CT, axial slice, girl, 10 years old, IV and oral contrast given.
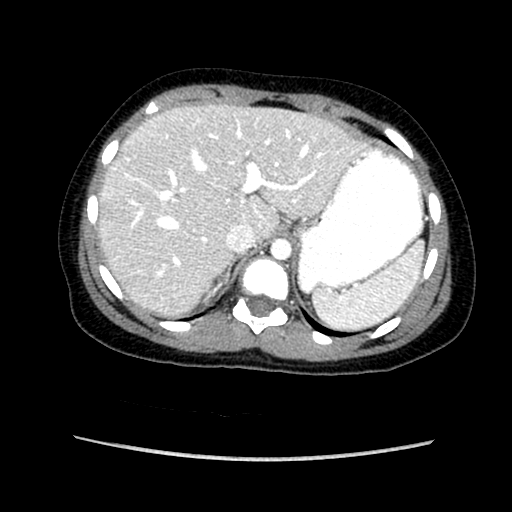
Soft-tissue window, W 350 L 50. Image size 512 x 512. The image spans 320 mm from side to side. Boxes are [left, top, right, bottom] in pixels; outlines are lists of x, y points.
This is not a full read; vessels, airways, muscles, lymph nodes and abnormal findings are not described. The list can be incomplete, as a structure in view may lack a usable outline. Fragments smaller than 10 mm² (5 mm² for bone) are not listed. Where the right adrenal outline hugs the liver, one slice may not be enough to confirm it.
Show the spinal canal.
At [248, 294, 273, 315].
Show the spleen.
Outline 420,238 424,242 424,248 417,280 405,300 388,317 358,330 337,329 319,317 312,302 316,288 325,287 342,293 357,286 392,264.
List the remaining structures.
- Liver: outline 198,105 267,107 309,114 331,122 366,145 346,163 325,202 315,213 297,217 278,210 278,222 267,236 236,253 187,310 169,316 140,305 113,275 100,237 101,199 112,162 137,127 162,112
- Stomach: outline 369,147 392,153 415,175 423,202 421,232 395,259 365,279 344,287 319,284 306,293 297,281 300,244 294,228 324,208 345,169
- Right adrenal gland: outline 233,259 234,262 230,267 227,281 224,284 223,283 225,275
- Bones: [87, 196, 98, 223]; outline 100,266 105,267 115,280 122,295 120,298 112,292 103,280 99,270; [102, 140, 118, 164]; [146, 102, 157, 113]; [160, 321, 190, 332]; outline 240,299 244,301 250,314 253,316 266,317 277,308 280,308 286,315 287,319 284,323 280,325 269,325 259,333 255,333 245,322 240,321 233,314 233,308; [243, 259, 287, 299]; [312, 331, 331, 344]; outline 398,317 400,320 393,329 377,337 371,336 382,324; outline 387,129 396,132 404,139 412,151 412,157 408,156 390,139 385,132; outline 432,249 435,249 437,251 437,258 431,273 427,278 425,278 423,271 428,255; [428, 193, 440, 223]
- Skin surface: outline 201,67 351,82 389,98 416,121 437,149 457,187 473,242 473,304 465,325 453,340 425,357 388,371 355,375 299,375 227,367 186,367 140,359 107,347 79,326 70,307 58,252 60,211 72,175 97,133 132,94 164,74